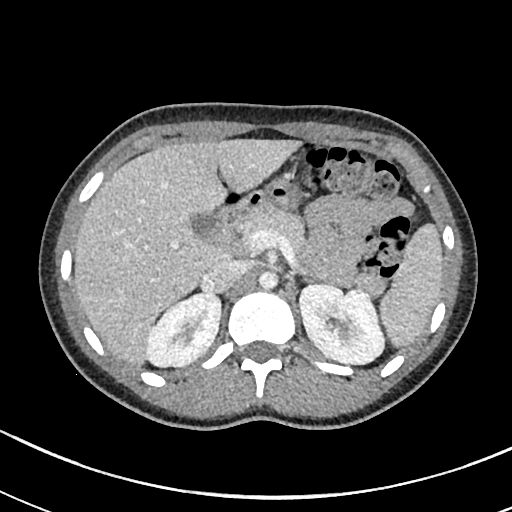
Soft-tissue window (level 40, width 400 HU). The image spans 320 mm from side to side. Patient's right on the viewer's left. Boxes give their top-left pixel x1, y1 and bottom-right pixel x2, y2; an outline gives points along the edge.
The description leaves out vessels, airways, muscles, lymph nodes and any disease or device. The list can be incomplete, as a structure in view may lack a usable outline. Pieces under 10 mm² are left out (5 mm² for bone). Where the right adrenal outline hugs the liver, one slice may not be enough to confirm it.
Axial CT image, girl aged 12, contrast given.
On this slice:
Liver at outline [240, 139, 305, 141, 273, 172, 242, 194, 230, 188, 220, 167, 216, 168, 226, 198, 213, 211, 192, 213, 187, 227, 204, 243, 234, 257, 211, 265, 188, 292, 157, 315, 145, 337, 143, 365, 120, 359, 106, 347, 89, 323, 74, 284, 76, 243, 90, 202, 121, 166, 141, 154, 175, 144]. Right kidney: outline [198, 293, 213, 293, 220, 299, 220, 321, 214, 340, 201, 356, 187, 365, 163, 368, 153, 365, 146, 358, 146, 347, 153, 326, 171, 305]. The gallbladder is at x1=189 y1=213 x2=216 y2=237. Duodenum: outline [260, 188, 263, 190, 266, 197, 273, 205, 264, 206, 245, 216, 235, 224, 229, 239, 229, 247, 231, 251, 215, 247, 207, 242, 206, 240, 215, 232, 217, 228, 218, 224, 216, 215, 224, 208, 236, 204, 248, 194]. Large intestine: x1=225 y1=192 x2=240 y2=205; outline [314, 146, 352, 148, 372, 157, 394, 162, 400, 168, 402, 176, 397, 196, 384, 200, 349, 192, 306, 188, 299, 175, 299, 159, 306, 148]; x1=360 y1=214 x2=413 y2=281. Pancreas: outline [265, 208, 276, 208, 284, 212, 301, 216, 304, 222, 304, 236, 302, 248, 298, 253, 294, 252, 290, 240, 283, 233, 273, 229, 257, 229, 252, 231, 246, 238, 248, 256, 239, 257, 235, 254, 231, 246, 234, 228, 243, 219]; x1=355 y1=273 x2=387 y2=296. Spinal canal at x1=247 y1=340 x2=273 y2=362. The stomach is at x1=264 y1=176 x2=302 y2=211. Left kidney at outline [316, 283, 335, 286, 344, 294, 351, 289, 358, 289, 370, 299, 385, 339, 384, 348, 378, 357, 363, 365, 341, 363, 324, 355, 312, 343, 302, 321, 299, 296, 306, 286]. The small intestine is at outline [329, 194, 384, 202, 403, 197, 412, 203, 415, 210, 412, 215, 402, 212, 389, 215, 377, 224, 375, 232, 363, 235, 355, 274, 346, 287, 317, 280, 300, 263, 307, 238, 303, 210, 311, 200]. Spleen at outline [427, 223, 436, 228, 441, 243, 442, 276, 439, 293, 418, 336, 404, 347, 395, 347, 382, 324, 379, 304, 398, 273, 412, 237, 419, 227]. Bones: x1=61 y1=250 x2=71 y2=279; outline [99, 172, 103, 175, 99, 185, 86, 200, 80, 201, 79, 197, 82, 190, 87, 183]; outline [86, 327, 88, 327, 99, 340, 103, 350, 102, 354, 98, 353, 86, 339, 84, 334, 84, 329]; x1=141 y1=372 x2=165 y2=386; outline [229, 342, 232, 344, 232, 350, 217, 365, 212, 368, 205, 368, 202, 366, 202, 364, 207, 361, 221, 345]; outline [258, 292, 277, 296, 290, 309, 294, 331, 282, 344, 256, 339, 239, 345, 229, 332, 228, 325, 234, 305, 244, 296]; outline [246, 358, 259, 364, 262, 364, 270, 359, 278, 359, 281, 362, 281, 367, 278, 370, 272, 369, 266, 374, 262, 395, 260, 397, 256, 394, 256, 381, 253, 372, 250, 369, 243, 370, 241, 368, 242, 362]; x1=316 y1=362 x2=352 y2=375; x1=381 y1=356 x2=403 y2=376; outline [441, 303, 444, 305, 444, 315, 439, 325, 434, 331, 432, 331, 430, 328, 431, 318, 434, 310]; x1=443 y1=226 x2=453 y2=248. Skin surface: outline [189, 102, 325, 104, 366, 110, 405, 127, 441, 166, 471, 222, 477, 252, 477, 287, 471, 315, 458, 341, 433, 373, 407, 397, 369, 419, 346, 427, 304, 429, 270, 421, 252, 421, 203, 431, 165, 425, 128, 409, 96, 388, 70, 361, 48, 320, 38, 278, 40, 243, 52, 204, 77, 166, 123, 122, 151, 108].